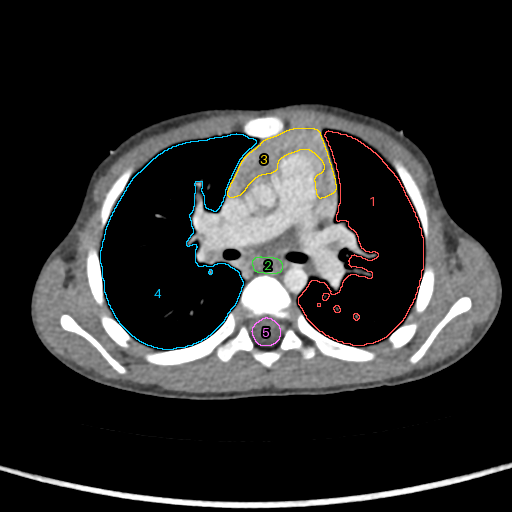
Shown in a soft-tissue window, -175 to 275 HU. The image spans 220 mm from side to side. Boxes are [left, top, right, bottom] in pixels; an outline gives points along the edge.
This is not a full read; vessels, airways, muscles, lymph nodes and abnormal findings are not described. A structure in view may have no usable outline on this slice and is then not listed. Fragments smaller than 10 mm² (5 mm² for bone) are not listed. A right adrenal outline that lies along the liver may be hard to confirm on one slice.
Axial CT image, 2-year-old boy, contrast given.
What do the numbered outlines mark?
1: left lung
2: esophagus
3: thymus
4: right lung
5: spinal canal
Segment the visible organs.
- Spinal canal: [251, 317, 280, 345]
- Right lung: outline 236,133 253,138 256,143 239,160 216,211 205,207 202,182 195,182 194,206 189,215 193,233 186,244 196,244 195,261 199,266 225,263 239,272 243,285 237,301 224,321 201,341 173,349 147,345 119,323 104,292 100,250 110,216 132,178 164,150 185,142
- Left lung: outline 328,130 357,139 382,159 403,187 423,237 421,278 405,317 386,337 364,345 343,343 325,335 306,318 298,304 298,297 311,280 324,282 334,294 350,274 370,278 370,271 351,267 348,260 354,254 368,260 378,255 361,248 347,221 336,220 340,184 336,164 324,136
- Thymus: outline 293,128 314,128 320,132 335,178 335,191 325,197 319,198 317,196 314,178 323,170 324,165 313,152 308,149 300,149 282,157 278,161 275,171 256,177 240,195 229,197 227,195 228,188 243,158 263,140
- Esophagus: [252, 256, 282, 273]
- Bones: outline 63,315 68,315 85,332 89,334 124,369 124,372 121,373 115,369 98,349 83,336 64,329 60,322 60,319; [87, 251, 102, 303]; outline 128,171 129,175 127,180 111,205 107,217 103,223 101,211 106,197 114,184; [102, 316, 129, 346]; outline 230,314 234,318 233,330 206,355 179,364 163,365 153,363 148,360 148,355 189,348 203,342 213,335 225,323; outline 242,328 246,330 252,343 252,348 250,350 238,349 231,355 228,360 223,361 218,356 218,350 232,341 238,335; [242, 276, 290, 317]; [245, 118, 281, 137]; [254, 353, 279, 366]; [281, 330, 301, 349]; outline 301,315 304,320 315,331 324,337 339,344 369,352 373,355 372,358 365,361 353,361 340,359 323,353 317,346 316,342 312,338 303,333 298,327 298,318; [390, 324, 416, 347]; outline 397,166 402,167 408,173 419,192 426,211 426,234 416,206 400,176; outline 462,297 469,298 471,302 469,309 454,316 448,321 437,333 423,355 415,362 412,362 411,358 413,355 424,344 430,334 445,317 452,306; [416, 270, 433, 311]
- Skin surface: outline 298,103 336,106 381,120 403,133 423,153 447,210 485,249 499,276 497,312 475,346 447,367 405,383 329,394 231,399 182,399 127,391 94,381 54,356 35,329 32,295 44,263 72,225 90,178 102,160 134,133 168,118 202,110 259,109